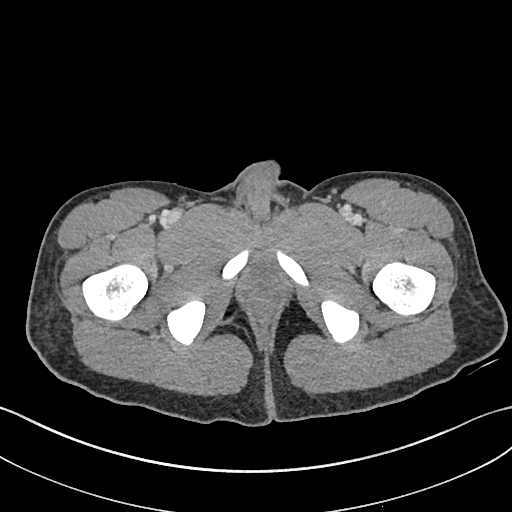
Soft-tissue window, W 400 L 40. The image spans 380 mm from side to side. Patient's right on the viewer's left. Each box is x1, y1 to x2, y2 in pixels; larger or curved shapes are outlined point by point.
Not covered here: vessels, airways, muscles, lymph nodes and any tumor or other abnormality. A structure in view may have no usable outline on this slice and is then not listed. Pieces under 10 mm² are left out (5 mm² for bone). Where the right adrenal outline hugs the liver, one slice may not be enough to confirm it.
CT, axial slice, 15-year-old male, contrast given.
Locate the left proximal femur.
Outline [393, 262, 400, 262, 422, 269, 435, 278, 435, 288, 431, 300, 423, 310, 409, 314, 398, 313, 373, 291, 372, 282, 378, 272, 386, 264].
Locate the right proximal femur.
Outline [123, 264, 136, 266, 143, 272, 147, 280, 147, 289, 140, 300, 123, 317, 119, 319, 100, 317, 89, 309, 83, 294, 82, 284, 94, 274].
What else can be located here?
- Other bones: x1=167 y1=300 x2=205 y2=344; outline [245, 250, 248, 253, 247, 260, 243, 267, 232, 277, 225, 278, 222, 274, 225, 265, 232, 258]; outline [279, 251, 291, 258, 301, 268, 307, 280, 306, 285, 298, 283, 280, 265, 277, 256, 277, 253]; x1=321 y1=300 x2=359 y2=342
- Skin surface: outline [261, 161, 273, 162, 285, 178, 306, 188, 341, 174, 381, 171, 419, 176, 445, 190, 467, 220, 481, 271, 507, 317, 507, 333, 498, 350, 487, 360, 403, 401, 351, 415, 257, 426, 231, 421, 196, 423, 137, 405, 113, 403, 63, 381, 45, 366, 28, 340, 26, 313, 44, 234, 63, 204, 90, 188, 133, 180, 170, 182, 208, 192, 226, 185, 245, 168]